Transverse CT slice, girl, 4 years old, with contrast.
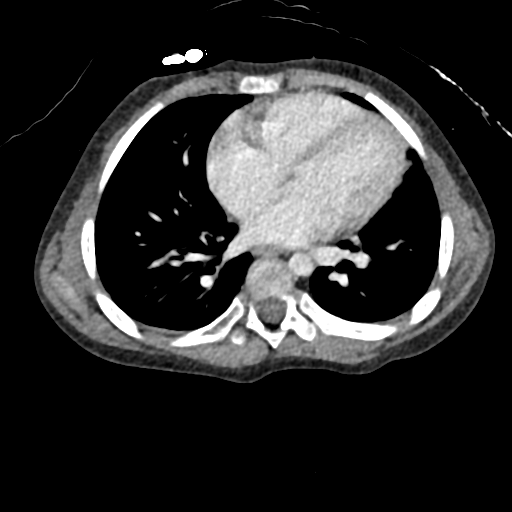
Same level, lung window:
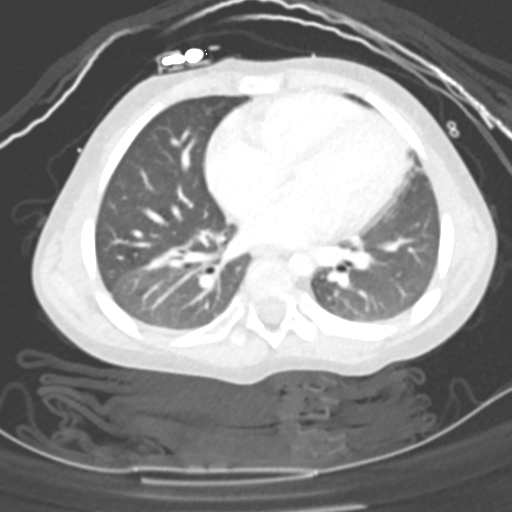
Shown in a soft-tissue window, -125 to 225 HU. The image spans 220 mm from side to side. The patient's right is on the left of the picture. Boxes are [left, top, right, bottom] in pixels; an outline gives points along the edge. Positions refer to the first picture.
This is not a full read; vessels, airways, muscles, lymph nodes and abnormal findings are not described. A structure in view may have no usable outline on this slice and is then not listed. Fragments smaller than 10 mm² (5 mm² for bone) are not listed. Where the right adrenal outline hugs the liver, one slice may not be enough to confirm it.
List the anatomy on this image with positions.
The right lung is at outline 207,95 245,95 249,98 231,111 215,129 207,144 204,160 207,187 226,221 236,230 217,253 181,253 171,249 151,265 180,267 189,262 205,265 217,259 221,267 244,253 249,254 251,260 239,289 226,308 208,323 190,329 151,325 123,310 102,282 95,246 98,210 116,166 144,126 159,112 180,100 with a hole 204,273 215,276 209,289 199,284 199,277. The heart is at outline 293,92 334,94 381,116 403,138 403,171 386,200 350,236 310,249 282,247 273,243 248,244 238,220 219,202 209,185 207,156 210,142 220,125 238,109 262,98. Esophagus: [251, 245, 277, 256]. Vertebral canal at [257, 297, 286, 322]. Left lung at outline 416,172 422,172 429,181 439,220 437,257 425,289 411,305 389,317 368,319 360,314 350,319 329,311 314,295 310,285 314,275 325,269 325,278 329,282 344,290 352,289 351,269 367,270 376,263 365,249 362,237 389,214 with a hole 400,236 412,241 395,252 386,252 379,247. Bone: [81, 220, 94, 277]; outline 98,294 101,294 108,298 133,322 136,331 140,336 139,337 126,333 111,321 100,307 97,300; outline 158,104 161,104 161,107 145,122 135,134 115,164 101,189 100,181 102,178 102,174 118,142 124,134 145,113; outline 235,298 238,299 243,311 242,314 230,326 225,335 213,341 192,345 180,346 174,345 172,343 189,333 203,328 213,322 230,307; [241, 77, 277, 92]; outline 282,296 291,297 295,301 296,311 309,324 313,326 315,329 315,334 312,339 305,339 301,337 294,329 288,328 284,332 277,345 274,347 266,338 256,330 247,326 248,315 251,307 266,332 281,332 283,330 281,328 281,324 286,316 287,311 287,301; outline 304,294 306,294 321,309 342,320 379,326 390,326 395,328 395,330 390,334 376,340 364,340 325,333 313,319 303,311 300,302; outline 368,93 371,93 376,96 389,106 411,128 419,140 423,151 422,155 380,110 366,98 366,95; [411, 290, 439, 323]; [439, 216, 453, 276]. Body surface (skin) at outline 296,58 329,58 368,68 402,88 441,129 471,177 493,228 495,247 491,269 471,312 436,345 365,373 293,369 253,381 228,381 122,365 99,357 73,341 54,322 40,300 34,281 34,262 48,219 84,149 104,119 137,86 157,76 198,70 226,60 268,63.